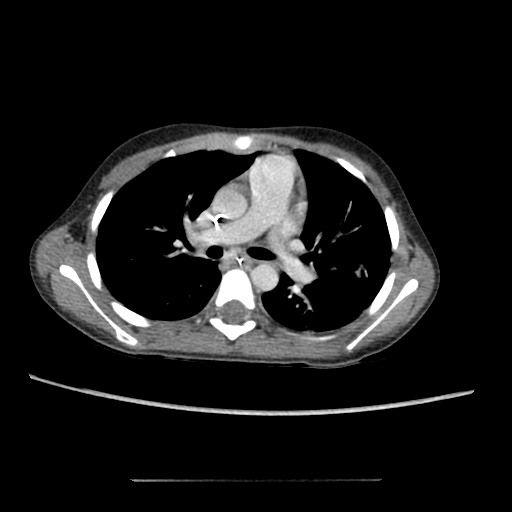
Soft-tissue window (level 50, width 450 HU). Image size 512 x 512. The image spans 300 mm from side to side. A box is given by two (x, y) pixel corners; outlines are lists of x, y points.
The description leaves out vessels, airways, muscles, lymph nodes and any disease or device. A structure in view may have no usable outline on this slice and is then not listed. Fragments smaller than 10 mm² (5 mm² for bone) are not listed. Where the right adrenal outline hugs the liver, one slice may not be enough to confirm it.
Transverse CT slice, 7-year-old male, IV contrast given.
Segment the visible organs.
Right lung: outline (199, 150) (220, 150) (234, 156) (252, 154) (254, 157) (244, 171) (217, 189) (209, 204) (195, 218) (192, 219) (186, 209) (184, 211) (181, 218) (183, 230) (171, 243) (174, 249) (165, 256) (172, 258) (185, 254) (216, 263) (221, 276) (207, 302) (187, 317) (152, 319) (127, 307) (104, 282) (96, 256) (98, 229) (112, 199) (128, 182) (161, 160); (206, 249)-(212, 257); about 52.9 cm² on this slice. Heart at outline (272, 153) (294, 161) (303, 178) (306, 210) (297, 236) (278, 249) (261, 244) (201, 241) (194, 232) (194, 224) (215, 195) (248, 170) (257, 158); about 26.0 cm² on this slice. Spinal canal: (223, 300)-(246, 323). Esophagus: (227, 252)-(250, 269); about 1.1 cm² on this slice. The left lung is at outline (299, 150) (337, 164) (367, 187) (383, 213) (390, 244) (387, 272) (371, 302) (348, 323) (321, 331) (307, 326) (302, 329) (288, 327) (277, 321) (262, 302) (262, 295) (274, 289) (281, 275) (285, 274) (292, 282) (287, 296) (301, 298) (310, 309) (310, 302) (302, 290) (319, 276) (314, 262) (302, 259) (314, 251) (321, 236) (318, 234) (310, 247) (300, 237) (308, 214) (309, 198) (306, 179) (295, 153); about 44.4 cm² on this slice. Skeleton at outline (62, 265) (68, 265) (75, 271) (84, 289) (95, 304) (112, 322) (134, 338) (136, 340) (135, 344) (132, 345) (120, 340) (117, 337) (116, 330) (92, 305) (83, 290) (73, 280) (66, 277) (60, 272) (59, 268); (87, 254)-(100, 288); outline (110, 192) (111, 197) (109, 202) (95, 229) (93, 230) (91, 223) (94, 212) (103, 197); outline (113, 302) (121, 305) (142, 317) (148, 324) (146, 326) (139, 326) (125, 320) (114, 310) (112, 306); outline (212, 318) (218, 318) (224, 324) (240, 326) (247, 321) (251, 320) (255, 323) (255, 325) (248, 331) (241, 333) (234, 339) (230, 339) (211, 323) (210, 320); (216, 269)-(254, 309); (234, 137)-(251, 149); outline (338, 158) (345, 160) (359, 170) (362, 173) (364, 180) (345, 168) (337, 160); outline (411, 279) (415, 279) (417, 281) (417, 287) (399, 301) (375, 326) (350, 349) (348, 349) (348, 345) (367, 329) (392, 304) (402, 288); outline (392, 273) (394, 273) (395, 276) (390, 292) (380, 307) (375, 312) (370, 313) (370, 307) (373, 301) (382, 288) (386, 279); outline (388, 207) (393, 212) (395, 220) (398, 225) (399, 237) (396, 248) (394, 248) (392, 245) (392, 240) (385, 215) (385, 210). The outer skin contour is at outline (180, 123) (240, 128) (315, 126) (337, 130) (368, 146) (396, 177) (435, 255) (439, 280) (426, 311) (388, 348) (335, 368) (211, 363) (124, 355) (102, 347) (68, 324) (43, 299) (32, 279) (30, 252) (35, 241) (70, 205) (99, 165) (117, 147) (148, 130).